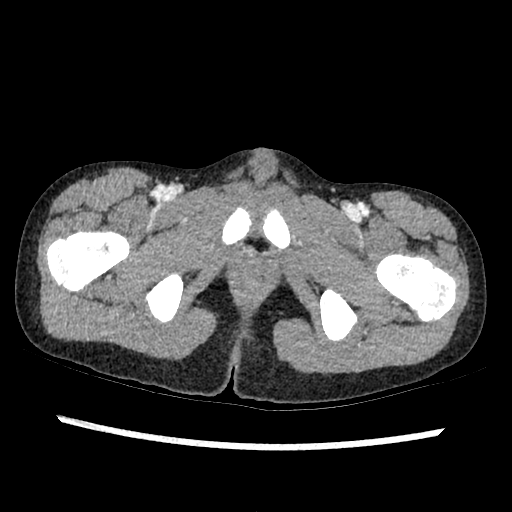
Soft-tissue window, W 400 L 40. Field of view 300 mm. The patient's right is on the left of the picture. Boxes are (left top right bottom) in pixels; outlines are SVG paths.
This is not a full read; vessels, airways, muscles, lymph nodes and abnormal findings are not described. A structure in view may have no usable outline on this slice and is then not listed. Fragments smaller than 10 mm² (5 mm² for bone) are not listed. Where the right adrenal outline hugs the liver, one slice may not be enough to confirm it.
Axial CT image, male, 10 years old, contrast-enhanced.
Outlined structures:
- Upper right femur: outline M79 233L116 234L127 242L128 252L81 288L73 290L60 283L53 275L49 266L48 252L50 246L56 241L65 240Z
- Rectum: (237 273 261 299)
- Prostate gland: (243 253 264 272)
- Upper left femur: outline M394 255L425 259L452 278L455 283V296L451 305L442 315L435 319H423L406 301L382 284L376 272L378 264L384 258Z
- Remaining bones: (146 274 183 322); (222 208 251 244); (263 210 290 248); (319 289 357 340)
- Body surface (skin): outline M251 148L285 152L335 182H382L408 186L429 192L453 207L477 242L485 275V314L479 335L470 350L451 366L417 383L343 401L281 405L247 400L227 391L212 396L185 395L109 377L48 355L29 340L18 318L14 297L18 249L32 208L56 180L76 168L97 162L134 160L196 168Z